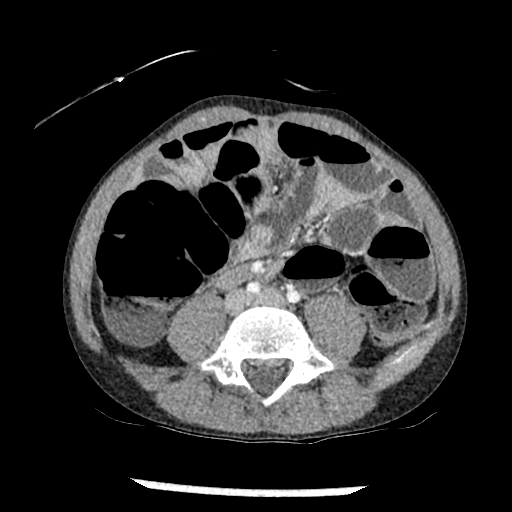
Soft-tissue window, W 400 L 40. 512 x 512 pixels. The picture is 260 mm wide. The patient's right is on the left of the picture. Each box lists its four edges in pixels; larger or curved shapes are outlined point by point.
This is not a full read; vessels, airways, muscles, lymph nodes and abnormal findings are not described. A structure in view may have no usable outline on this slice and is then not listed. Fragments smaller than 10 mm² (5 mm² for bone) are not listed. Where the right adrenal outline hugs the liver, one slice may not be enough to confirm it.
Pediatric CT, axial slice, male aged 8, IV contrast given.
Outlined structures:
The small intestine is at outline (246, 116) (278, 118) (341, 134) (377, 154) (399, 177) (419, 213) (433, 259) (435, 284) (431, 294) (424, 299) (401, 296) (361, 256) (319, 242) (317, 236) (330, 216) (326, 212) (302, 221) (284, 250) (255, 258) (249, 263) (254, 274) (261, 274) (281, 260) (271, 279) (244, 281) (226, 289) (214, 288) (211, 285) (213, 279) (230, 262) (234, 248) (246, 233) (252, 213) (264, 193) (265, 182) (261, 175) (247, 171) (228, 182) (210, 179) (194, 188) (156, 176) (145, 177) (129, 186) (126, 182) (147, 154) (162, 142) (193, 128). Large intestine at outline (249, 173) (261, 178) (263, 190) (251, 209) (243, 234) (233, 244) (227, 263) (176, 306) (159, 340) (147, 346) (132, 347) (116, 339) (103, 321) (100, 293) (93, 271) (96, 243) (116, 197) (150, 178) (196, 190) (207, 182) (231, 185) (235, 177); outline (311, 244) (341, 251) (350, 265) (366, 264) (394, 294) (424, 303) (427, 312) (418, 328) (398, 343) (377, 345) (371, 338) (368, 322) (348, 295) (344, 277) (316, 292) (301, 291) (285, 281) (279, 274) (281, 265) (294, 252). Bones at outline (263, 306) (293, 314) (314, 348) (333, 365) (332, 369) (321, 372) (305, 383) (292, 385) (267, 405) (263, 401) (281, 385) (293, 367) (290, 358) (244, 358) (240, 362) (240, 369) (249, 388) (234, 383) (224, 384) (213, 369) (203, 369) (201, 365) (217, 351) (230, 326) (242, 312). Skin surface: outline (221, 95) (261, 97) (339, 110) (408, 161) (439, 199) (455, 230) (463, 257) (467, 287) (465, 325) (459, 349) (447, 374) (436, 389) (407, 414) (369, 431) (327, 439) (244, 442) (202, 437) (168, 429) (128, 410) (97, 384) (80, 360) (66, 324) (62, 282) (66, 250) (84, 203) (106, 171) (134, 145) (185, 107).